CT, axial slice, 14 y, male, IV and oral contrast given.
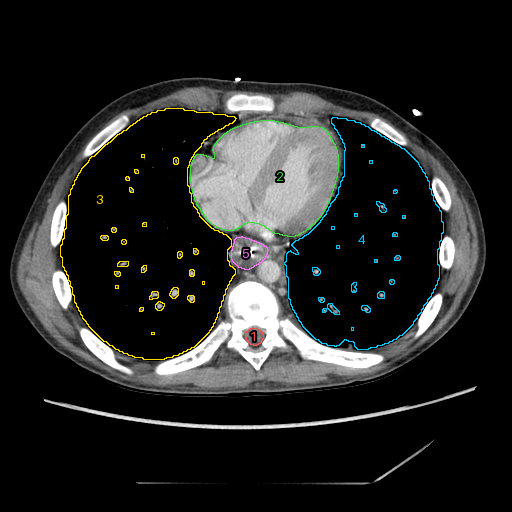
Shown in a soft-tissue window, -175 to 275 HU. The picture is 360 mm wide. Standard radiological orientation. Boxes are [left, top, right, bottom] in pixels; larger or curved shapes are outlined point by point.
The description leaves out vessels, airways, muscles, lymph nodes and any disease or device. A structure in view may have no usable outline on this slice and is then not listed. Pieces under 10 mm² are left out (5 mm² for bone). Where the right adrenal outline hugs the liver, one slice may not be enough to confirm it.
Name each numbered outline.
1: spinal canal
2: heart
3: right lung
4: left lung
5: esophagus
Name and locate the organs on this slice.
[{"structure": "right lung", "location": ["outline 165,108 212,112 236,118 203,141 187,168 191,201 199,215 212,228 231,239 227,259 235,274 225,290 213,326 194,347 164,359 143,359 123,353 103,341 82,318 62,266 60,245 66,227 68,195 81,168 117,134 143,116 with a hole 174,287 178,294 173,298 169,294 with a hole 159,301 164,304 160,310 155,307"]},
{"structure": "heart", "location": ["outline 260,120 274,120 298,127 322,127 337,149 338,172 327,206 314,224 295,236 274,233 253,222 234,230 216,227 206,219 192,193 190,165 194,156 203,154 213,158 213,146 224,133"]},
{"structure": "esophagus", "location": ["outline 241,236 263,244 267,247 268,250 265,258 261,262 249,269 238,267 231,259 231,250 234,239 236,237"]},
{"structure": "spinal canal", "location": ["outline 250,328 257,328 262,332 263,338 260,343 253,345 246,340 245,332"]},
{"structure": "left lung", "location": ["outline 332,117 360,122 404,148 425,173 443,222 437,250 439,278 431,296 402,335 368,349 357,349 352,341 345,339 336,346 321,343 302,326 288,298 286,253 290,250 298,253 291,244 320,221 338,193 344,175 345,148 331,123 with a hole 377,201 384,205 384,212 379,209 with a hole 329,303 339,312 338,314 327,307"]},
{"structure": "bones", "location": ["outline 61,203 65,205 65,220 63,225 63,231 60,240 55,245 53,245 50,239 51,223 54,212", "outline 59,271 64,274 71,293 70,299 66,307 64,307 59,302 52,284 52,277 54,273", "outline 82,329 88,330 106,345 112,351 115,361 119,365 128,369 130,372 129,373 121,369 112,367 91,351 82,339 80,333", "outline 122,115 127,117 126,124 100,147 92,153 86,155 86,148 95,135 109,126", "outline 244,282 256,282 267,288 277,304 277,320 288,320 318,344 342,351 375,354 382,359 366,368 350,368 309,359 280,326 277,334 285,345 273,346 257,370 235,348 228,346 232,336 230,328 226,339 205,362 181,372 159,374 156,369 160,364 191,351 222,323 232,323 229,295 with a hole 252,325 262,327 266,332 262,342 266,349 256,353 242,349 247,346 242,330", "outline 237,95 261,96 264,98 268,98 272,103 272,108 270,110 229,109 228,101 233,96", "outline 376,119 387,124 396,131 403,138 405,143 399,143 395,141 372,126 372,122", "outline 438,294 441,296 441,304 438,312 426,329 420,334 416,335 419,329 418,321 422,312 430,300", "outline 435,179 440,180 449,193 450,204 447,209 443,208 439,204 434,195 432,183", "outline 446,237 449,238 454,245 454,257 449,267 444,267 440,262 440,246 442,241"]},
{"structure": "skin surface", "location": ["outline 180,78 329,86 371,98 410,119 464,176 477,202 483,225 485,260 481,277 469,303 452,327 428,349 389,375 373,381 295,393 234,392 214,397 144,393 110,383 57,352 29,321 12,289 12,254 26,216 63,149 95,114 129,92"]}]